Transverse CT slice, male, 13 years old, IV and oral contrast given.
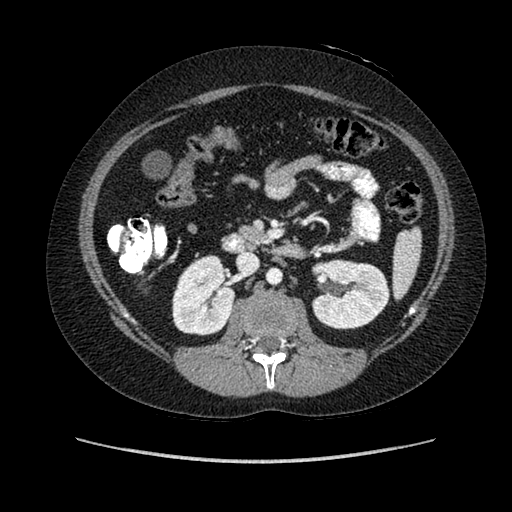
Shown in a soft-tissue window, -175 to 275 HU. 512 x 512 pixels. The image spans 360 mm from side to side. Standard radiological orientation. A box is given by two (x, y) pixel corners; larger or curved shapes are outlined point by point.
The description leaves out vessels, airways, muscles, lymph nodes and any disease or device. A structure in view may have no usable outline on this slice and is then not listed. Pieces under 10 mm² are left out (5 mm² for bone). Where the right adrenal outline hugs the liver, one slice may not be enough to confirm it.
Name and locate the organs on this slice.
The large bowel is at outline (137, 212) (142, 212) (147, 215) (152, 234) (152, 251) (143, 273) (146, 281) (144, 287) (140, 287) (135, 278) (120, 267) (118, 257) (112, 252) (106, 241) (107, 231) (111, 226) (120, 224) (130, 214); outline (215, 123) (224, 126) (231, 125) (238, 131) (240, 151) (228, 152) (219, 149) (215, 152) (212, 163) (206, 164) (200, 161) (195, 165) (197, 180) (194, 187) (199, 197) (195, 204) (178, 210) (158, 206) (153, 200) (153, 195) (173, 170) (183, 151) (186, 145) (184, 136) (195, 131) (206, 132); outline (318, 113) (341, 113) (354, 116) (386, 134) (390, 140) (391, 147) (386, 151) (359, 158) (338, 155) (327, 149) (301, 120) (304, 116); outline (410, 175) (415, 175) (422, 181) (426, 192) (423, 210) (419, 221) (408, 224) (402, 222) (394, 212) (387, 209) (382, 204) (381, 196) (388, 188); area 48.8 cm². The gallbladder is at outline (155, 150) (166, 151) (170, 155) (172, 161) (171, 168) (168, 173) (162, 178) (158, 179) (148, 177) (142, 171) (142, 162) (144, 158) (149, 153); area 3.6 cm². Small bowel at outline (155, 220) (163, 220) (167, 224) (169, 230) (169, 244) (167, 250) (164, 255) (159, 259) (155, 258) (154, 251) (153, 222); outline (316, 153) (330, 159) (364, 165) (377, 177) (380, 187) (373, 201) (382, 217) (382, 234) (377, 245) (363, 240) (343, 252) (311, 258) (308, 255) (318, 242) (334, 240) (348, 231) (353, 193) (346, 182) (329, 181) (316, 172) (303, 172) (297, 177) (295, 190) (283, 201) (270, 199) (240, 183) (224, 191) (233, 170) (260, 177) (272, 157) (281, 156) (292, 160); area 32.1 cm². Right kidney at outline (208, 254) (218, 257) (224, 271) (222, 285) (234, 292) (231, 312) (225, 324) (213, 333) (185, 332) (178, 329) (173, 320) (174, 289) (181, 273) (195, 260); area 18.8 cm². Duodenum at outline (232, 232) (237, 233) (244, 240) (246, 244) (244, 251) (229, 252) (222, 248) (221, 239); outline (291, 244) (301, 246) (304, 249) (305, 254) (302, 257) (298, 258) (268, 252) (269, 250) (278, 246); area 3.9 cm². Pancreas at outline (242, 225) (252, 226) (266, 233) (268, 236) (267, 240) (258, 244) (254, 248) (250, 247) (248, 241) (238, 231) (238, 229); area 2.1 cm². Vertebral canal at outline (267, 334) (273, 334) (277, 336) (279, 339) (279, 344) (277, 348) (271, 352) (264, 351) (259, 346) (258, 343) (259, 338). The left kidney is at outline (330, 260) (368, 263) (383, 273) (389, 299) (368, 323) (354, 328) (335, 328) (322, 323) (315, 316) (312, 302) (317, 296) (330, 294) (339, 297) (349, 287) (331, 281) (322, 271) (311, 272) (314, 265); area 19.5 cm². Spleen: outline (416, 225) (420, 227) (422, 236) (419, 263) (409, 288) (397, 301) (394, 297) (392, 282) (396, 236) (401, 229) (410, 229); area 8.2 cm². The bone is at (124, 312)-(135, 322); outline (279, 352) (284, 353) (285, 358) (276, 365) (273, 373) (273, 386) (270, 388) (266, 384) (264, 367) (258, 361) (256, 361) (253, 356) (256, 353) (261, 353) (269, 357). Body surface (skin) at outline (254, 45) (295, 46) (333, 52) (382, 74) (422, 110) (447, 141) (469, 178) (479, 206) (485, 238) (485, 284) (477, 315) (467, 335) (448, 360) (420, 385) (392, 401) (350, 415) (318, 418) (264, 411) (218, 420) (144, 405) (111, 388) (81, 361) (60, 331) (50, 305) (46, 283) (46, 246) (52, 211) (70, 166) (89, 138) (130, 92) (162, 69) (211, 50).